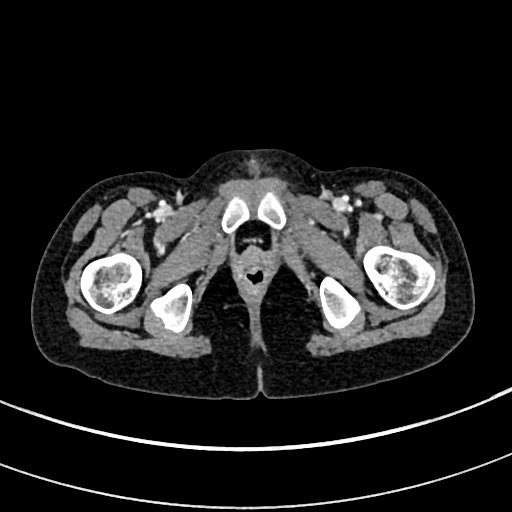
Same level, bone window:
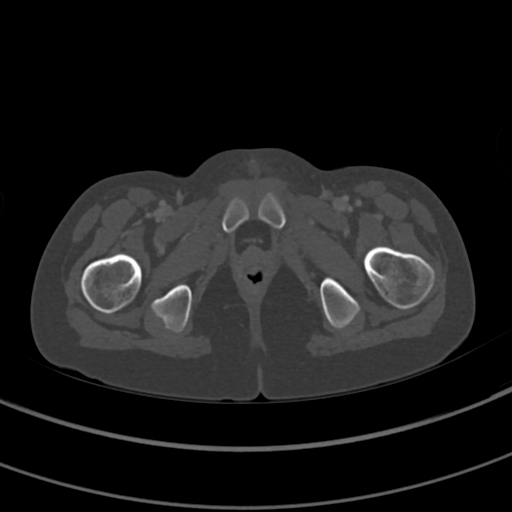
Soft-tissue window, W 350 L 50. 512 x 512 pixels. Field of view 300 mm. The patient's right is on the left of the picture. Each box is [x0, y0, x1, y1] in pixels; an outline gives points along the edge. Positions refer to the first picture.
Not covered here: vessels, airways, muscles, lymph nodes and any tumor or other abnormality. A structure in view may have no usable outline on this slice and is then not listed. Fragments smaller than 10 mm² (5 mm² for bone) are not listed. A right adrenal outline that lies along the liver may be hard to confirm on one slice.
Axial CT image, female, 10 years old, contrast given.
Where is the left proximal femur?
Outline 379,246 386,246 398,252 415,254 433,270 433,283 427,294 416,305 409,308 396,307 389,303 377,290 366,271 364,260 369,250.
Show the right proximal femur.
Outline 118,254 131,256 139,264 141,269 140,285 133,299 126,305 111,312 101,311 94,308 84,295 81,286 82,275 90,263.
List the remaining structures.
Rectum: outline 253,265 259,265 264,270 266,275 261,290 257,294 253,294 243,280 243,273 245,269
Other bones: outline 179,284 184,284 190,289 191,306 189,316 185,325 181,330 175,331 168,328 163,320 154,312 152,308 152,303 154,300 165,295 172,288; outline 236,198 243,202 249,214 248,217 232,231 227,232 222,227 222,221 230,203; outline 268,194 271,194 275,198 283,211 285,222 280,228 271,225 261,219 258,215 258,209 260,204; outline 325,278 332,278 335,280 356,301 359,306 359,310 353,318 342,327 335,327 332,325 324,313 320,298 320,285
Skin surface: outline 246,148 284,150 326,170 350,166 386,168 424,184 449,213 469,262 475,309 464,339 442,361 406,379 341,395 297,401 267,398 184,401 154,397 117,389 53,363 39,349 34,338 30,304 42,255 72,205 90,187 112,176 147,170 183,176 213,156